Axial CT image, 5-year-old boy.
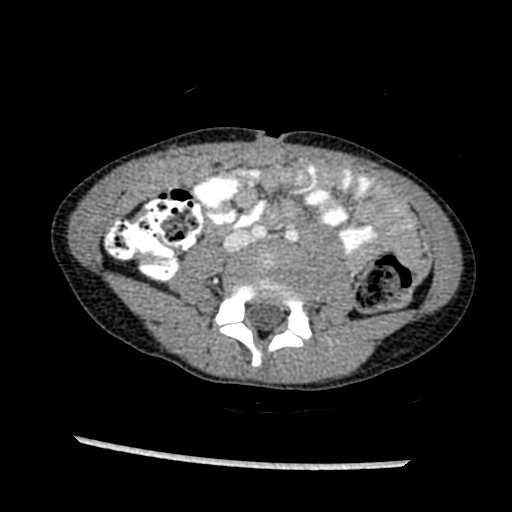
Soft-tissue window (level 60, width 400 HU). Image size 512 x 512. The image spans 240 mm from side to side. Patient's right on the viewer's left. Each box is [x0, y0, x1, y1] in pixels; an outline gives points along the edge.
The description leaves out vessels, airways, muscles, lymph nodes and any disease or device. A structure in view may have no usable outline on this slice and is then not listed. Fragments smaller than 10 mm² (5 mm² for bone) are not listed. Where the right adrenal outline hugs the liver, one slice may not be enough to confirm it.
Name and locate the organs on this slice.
The large intestine is at outline 158,177 173,178 186,185 199,201 205,218 199,238 179,255 175,273 165,281 148,276 134,261 118,261 104,246 104,229 117,206 138,184; outline 391,248 428,249 431,253 429,270 415,288 410,301 405,305 386,311 364,313 354,304 353,283 356,277 383,251. Small intestine at outline 288,163 338,166 386,186 412,211 419,228 421,247 389,246 353,274 348,270 338,235 319,222 254,222 247,228 232,229 218,245 204,238 206,213 190,189 194,181 231,168. Bones: outline 243,286 250,286 254,293 251,298 244,302 244,316 241,322 251,331 253,344 260,353 260,362 256,366 252,364 253,354 251,349 240,340 222,333 220,331 220,326 215,319 221,304 226,299 230,298 238,288; outline 289,299 298,300 302,303 301,308 307,318 311,335 306,339 302,338 301,340 303,344 300,346 284,346 271,351 269,349 269,346 273,338 276,335 283,333 288,328 288,318 291,313 291,309 286,303 286,301. Skin surface at outline 224,126 272,133 309,131 337,136 391,160 431,187 461,222 475,260 475,281 470,301 450,333 413,361 369,379 326,390 294,391 202,379 131,347 96,323 76,298 53,253 51,230 59,206 80,182 117,158 179,134.